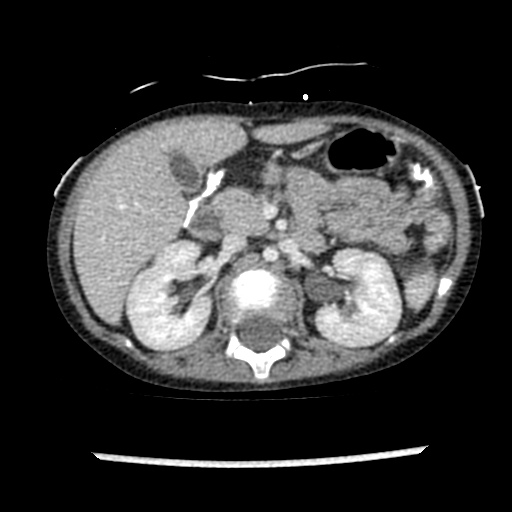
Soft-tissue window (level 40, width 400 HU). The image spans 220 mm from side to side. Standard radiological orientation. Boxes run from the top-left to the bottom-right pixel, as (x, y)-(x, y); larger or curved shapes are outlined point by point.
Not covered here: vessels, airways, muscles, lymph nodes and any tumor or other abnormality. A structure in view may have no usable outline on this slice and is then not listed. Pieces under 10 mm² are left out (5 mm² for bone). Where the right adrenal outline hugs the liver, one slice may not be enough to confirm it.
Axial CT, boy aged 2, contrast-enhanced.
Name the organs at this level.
Liver, right kidney, gallbladder, large intestine, duodenum, pancreas, spinal canal, small intestine, left kidney, stomach and spleen.
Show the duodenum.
Outline (205, 205) (209, 205) (211, 207) (213, 215) (221, 232) (222, 237) (216, 242) (204, 241) (196, 238) (191, 235) (189, 231) (189, 226) (194, 216) (198, 210); outline (306, 229) (316, 230) (322, 236) (326, 244) (326, 248) (323, 251) (308, 251) (295, 243) (292, 239) (292, 236) (295, 233).
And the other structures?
- Liver: outline (208, 121) (239, 125) (247, 134) (247, 142) (237, 151) (203, 167) (183, 147) (166, 155) (165, 171) (188, 207) (177, 236) (159, 246) (131, 278) (119, 324) (109, 324) (91, 305) (80, 282) (74, 256) (74, 231) (84, 193) (104, 162) (126, 142) (165, 126); outline (293, 123) (319, 124) (327, 126) (329, 127) (329, 129) (307, 139) (288, 143) (269, 143) (260, 141) (252, 134) (252, 131) (254, 129) (262, 126)
- Right kidney: outline (179, 240) (196, 241) (203, 249) (196, 261) (194, 277) (175, 282) (167, 289) (168, 312) (172, 317) (182, 315) (194, 296) (202, 292) (211, 300) (209, 320) (201, 335) (189, 345) (172, 351) (153, 350) (144, 346) (131, 329) (125, 311) (126, 295) (137, 274) (161, 250)
- Gallbladder: outline (179, 149) (183, 149) (189, 153) (201, 170) (201, 184) (199, 190) (196, 192) (188, 192) (178, 187) (174, 183) (166, 169) (166, 160) (168, 155)
- Large intestine: outline (220, 168) (225, 168) (226, 172) (218, 188) (199, 206) (189, 222) (187, 228) (183, 227) (182, 225) (188, 209) (190, 207) (189, 201) (198, 196) (206, 188) (208, 173) (210, 171) (215, 173); outline (406, 158) (420, 159) (435, 173) (441, 184) (441, 190) (435, 200) (446, 211) (453, 223) (452, 232) (433, 255) (427, 255) (424, 251) (424, 222) (415, 222) (412, 218) (411, 199) (415, 193) (415, 188) (403, 163)
- Pancreas: outline (231, 186) (243, 190) (262, 204) (265, 220) (269, 227) (267, 231) (255, 234) (238, 231) (228, 231) (225, 233) (222, 231) (212, 206) (212, 200) (221, 191)
- Spinal canal: outline (252, 316) (265, 316) (274, 321) (276, 327) (276, 338) (273, 343) (270, 345) (256, 346) (248, 345) (242, 340) (241, 326) (248, 318)
- Small intestine: outline (266, 163) (281, 167) (299, 166) (328, 181) (343, 176) (376, 178) (392, 192) (400, 183) (405, 185) (410, 191) (407, 203) (411, 223) (403, 228) (402, 233) (413, 237) (412, 246) (403, 253) (394, 254) (371, 240) (351, 242) (326, 235) (317, 227) (298, 228) (284, 199) (285, 185) (263, 184) (259, 180) (259, 173)
- Left kidney: outline (346, 247) (377, 252) (387, 260) (395, 278) (402, 306) (400, 320) (389, 336) (373, 345) (345, 347) (329, 341) (316, 326) (315, 314) (322, 306) (335, 306) (347, 317) (360, 310) (353, 299) (356, 290) (353, 279) (338, 272) (333, 263) (334, 254)
- Stomach: outline (357, 125) (366, 125) (392, 133) (397, 137) (400, 153) (395, 164) (382, 171) (359, 173) (337, 173) (328, 167) (324, 159) (326, 142) (341, 131)
- Spleen: outline (429, 270) (435, 274) (435, 285) (428, 299) (422, 307) (416, 312) (413, 308) (407, 307) (405, 304) (404, 285) (412, 278)
- Bones: (126, 341)-(131, 347); outline (232, 336) (234, 336) (237, 339) (240, 345) (251, 350) (256, 354) (265, 353) (277, 345) (280, 346) (285, 339) (287, 340) (289, 345) (288, 347) (285, 347) (283, 345) (282, 346) (285, 353) (284, 355) (276, 359) (270, 365) (267, 375) (265, 377) (259, 378) (256, 376) (254, 369) (247, 361) (234, 357) (232, 353) (230, 355) (227, 353) (230, 339); outline (251, 270) (264, 272) (273, 276) (277, 280) (274, 287) (275, 291) (271, 295) (273, 299) (268, 306) (260, 306) (257, 308) (241, 308) (238, 305) (236, 297) (233, 295) (234, 280) (241, 274); (438, 278)-(451, 295)
- Skin surface: outline (291, 99) (339, 100) (376, 108) (428, 133) (469, 169) (481, 197) (481, 242) (473, 280) (458, 311) (432, 341) (407, 359) (375, 373) (320, 386) (274, 392) (200, 393) (159, 387) (123, 372) (75, 332) (62, 314) (52, 290) (46, 253) (47, 232) (54, 195) (62, 176) (77, 159) (108, 137) (160, 110) (211, 100)